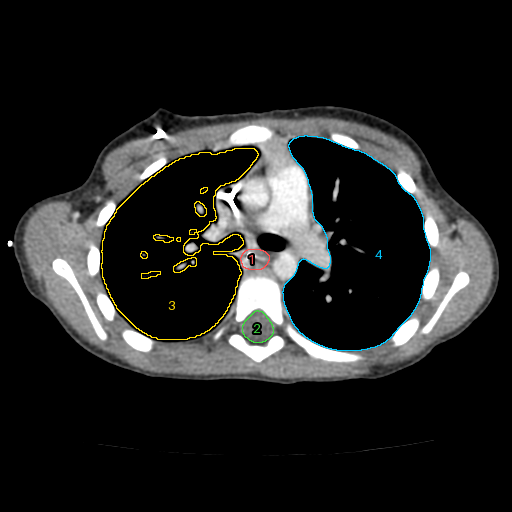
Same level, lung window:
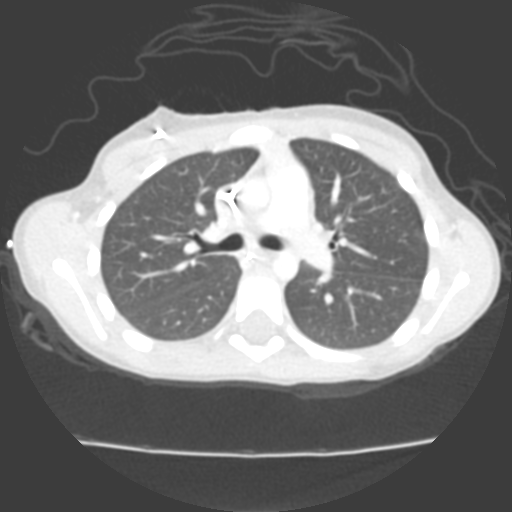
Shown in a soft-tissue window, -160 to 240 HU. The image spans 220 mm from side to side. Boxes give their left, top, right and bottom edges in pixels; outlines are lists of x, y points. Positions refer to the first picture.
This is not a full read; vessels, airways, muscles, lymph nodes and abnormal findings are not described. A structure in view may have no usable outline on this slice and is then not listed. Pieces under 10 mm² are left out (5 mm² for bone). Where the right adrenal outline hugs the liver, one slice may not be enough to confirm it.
Axial CT image, female aged 4, IV and oral contrast given.
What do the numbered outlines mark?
1: esophagus
2: spinal canal
3: right lung
4: left lung
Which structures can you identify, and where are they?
- Spinal canal: left=242, top=310, right=273, bottom=342
- Right lung: outline (234, 148) (254, 148) (258, 155) (238, 179) (221, 185) (215, 191) (215, 220) (199, 231) (197, 238) (190, 238) (183, 251) (192, 255) (202, 243) (217, 244) (232, 234) (240, 235) (243, 244) (238, 249) (213, 252) (232, 256) (237, 261) (241, 274) (235, 294) (223, 316) (204, 333) (187, 339) (151, 337) (136, 328) (116, 308) (106, 288) (101, 268) (106, 225) (116, 209) (165, 166) (191, 154) (216, 154) with a hole (192, 257) (196, 259) (194, 266) (188, 265) (179, 272) (173, 270) (175, 265)
- Left lung: outline (304, 135) (329, 139) (364, 152) (382, 163) (395, 174) (421, 210) (430, 261) (419, 301) (392, 336) (375, 347) (336, 350) (319, 345) (298, 331) (284, 305) (284, 284) (294, 274) (301, 259) (323, 268) (330, 262) (326, 235) (313, 216) (308, 180) (288, 147) (293, 138)
- Thymus: left=258, top=140, right=288, bottom=155
- Esophagus: left=240, top=249, right=269, bottom=269
- Bones: outline (58, 258) (64, 260) (71, 268) (96, 319) (105, 333) (106, 336) (104, 339) (100, 338) (96, 333) (85, 310) (84, 305) (73, 286) (64, 277) (56, 273) (53, 269) (52, 263) (54, 260); left=87, top=246, right=99, bottom=275; left=97, top=203, right=114, bottom=225; left=97, top=294, right=114, bottom=320; left=123, top=330, right=151, bottom=351; left=140, top=158, right=165, bottom=178; outline (233, 335) (240, 336) (249, 346) (261, 347) (265, 347) (274, 336) (278, 336) (282, 339) (283, 345) (278, 350) (271, 353) (260, 361) (256, 361) (230, 343) (229, 340); left=230, top=125, right=271, bottom=143; left=236, top=277, right=282, bottom=323; outline (288, 327) (290, 327) (301, 337) (317, 346) (328, 350) (351, 354) (357, 356) (357, 358) (352, 361) (329, 361) (314, 357) (293, 339) (288, 332); left=332, top=134, right=357, bottom=147; left=393, top=319, right=418, bottom=345; left=398, top=172, right=416, bottom=192; outline (460, 272) (465, 272) (469, 278) (469, 281) (450, 298) (431, 329) (426, 333) (423, 332) (422, 330) (437, 311) (437, 309) (452, 286) (455, 277); left=423, top=269, right=438, bottom=298; left=424, top=217, right=438, bottom=245
- Skin surface: outline (314, 106) (365, 112) (406, 133) (420, 148) (445, 189) (481, 224) (495, 249) (498, 276) (486, 307) (466, 328) (415, 363) (380, 377) (337, 381) (274, 383) (151, 376) (114, 365) (86, 350) (27, 287) (13, 246) (21, 218) (36, 203) (81, 182) (104, 148) (124, 131) (161, 112) (213, 115)